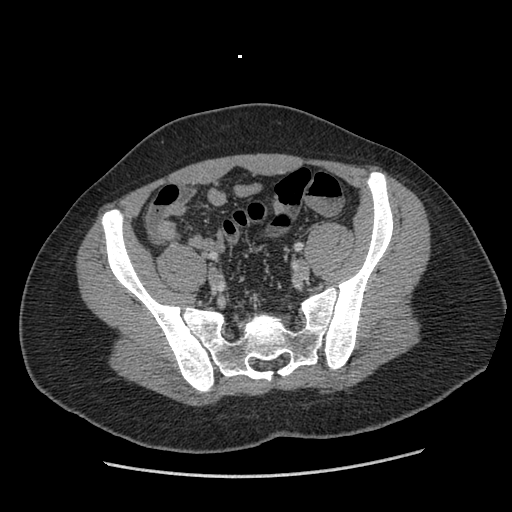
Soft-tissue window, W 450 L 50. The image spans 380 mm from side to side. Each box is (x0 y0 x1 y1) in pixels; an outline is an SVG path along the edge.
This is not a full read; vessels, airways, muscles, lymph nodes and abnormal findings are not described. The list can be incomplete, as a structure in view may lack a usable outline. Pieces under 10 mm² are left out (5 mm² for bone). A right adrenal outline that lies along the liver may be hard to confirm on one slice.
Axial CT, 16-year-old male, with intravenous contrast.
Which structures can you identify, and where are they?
- Small intestine: outline M255 182H261L262 190L258 194L251 197L220 204L206 203L203 197L204 192L208 189L223 188Z
- Large intestine: outline M168 182L178 183L183 188L185 192V197L180 208L175 213L169 215L158 227L150 229L146 227L144 222L146 209L155 192L163 184Z; outline M301 165L311 170L326 171L338 178L345 195L342 210L329 218L303 203L292 225L283 235L275 238L260 236V232L275 216L271 213L266 218L253 221L248 227L241 228L237 241L230 243L224 237L220 223L235 208H244L250 201H270L273 185Z
- Bones: outline M373 172L382 174L385 179L392 234L367 279L354 346L339 367L333 368L328 364L326 329L321 336V344L315 349V363L299 365L283 376L278 371L289 364L292 356L288 351L270 359L250 356L248 365L257 372H272L270 379H255L239 373L228 376L191 329L190 333L207 354L213 375V382L206 390L197 389L182 375L173 350L153 314L119 281L109 265L102 218L106 212L117 210L122 217L125 250L138 279L159 304L177 306L186 326L183 316L186 308H193L220 314L223 318L220 335L230 343L243 336L246 325L260 316L274 318L291 334L306 324L302 310L304 301L331 287L337 297L338 285L361 269L373 230V197L368 184Z
- Skin surface: outline M252 103L278 104L313 114L394 150L436 181L468 220L495 271L505 303L499 332L485 366L476 376L441 401L379 429L327 439L277 437L254 447L224 453H175L142 447L111 435L63 409L35 384L24 362L18 333L26 279L42 245L77 199L146 136L183 116Z